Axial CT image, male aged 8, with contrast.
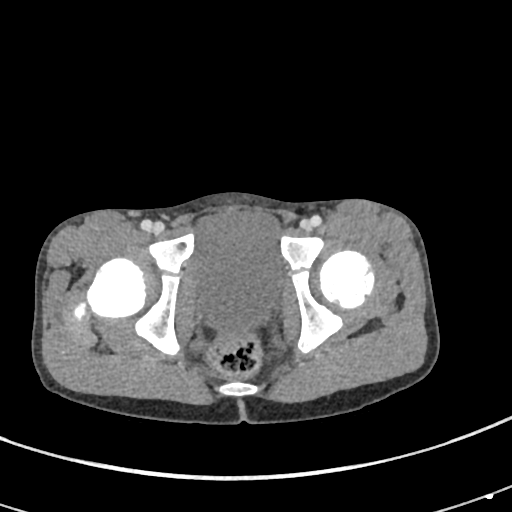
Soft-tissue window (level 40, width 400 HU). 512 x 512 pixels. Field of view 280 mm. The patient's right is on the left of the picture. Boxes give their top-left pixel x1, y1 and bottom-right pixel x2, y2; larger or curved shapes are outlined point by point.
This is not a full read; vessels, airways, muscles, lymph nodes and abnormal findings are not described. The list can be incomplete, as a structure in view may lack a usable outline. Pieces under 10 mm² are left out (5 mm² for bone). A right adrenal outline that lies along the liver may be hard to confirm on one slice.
On this slice:
| Structure | Location |
|---|---|
| Urinary bladder | outline [230, 211, 269, 212, 279, 224, 277, 294, 267, 321, 254, 330, 216, 329, 206, 324, 201, 315, 195, 223, 203, 216] |
| Rectum | outline [218, 331, 253, 333, 258, 336, 263, 346, 263, 364, 256, 376, 247, 380, 234, 381, 217, 377, 206, 369, 203, 363, 203, 354] |
| Right femoral head | x1=74 y1=301 x2=86 y2=321; outline [115, 258, 125, 258, 131, 261, 141, 270, 144, 277, 145, 300, 143, 306, 137, 312, 123, 317, 99, 315, 92, 310, 87, 300, 87, 292, 94, 280, 96, 271, 101, 265] |
| Left femoral head | outline [345, 250, 361, 253, 371, 264, 374, 275, 373, 288, 370, 295, 362, 304, 355, 307, 343, 307, 332, 303, 323, 295, 320, 287, 320, 269, 323, 263, 333, 254] |
| Other bones | outline [187, 234, 193, 237, 193, 249, 175, 274, 178, 283, 173, 313, 173, 329, 178, 349, 175, 353, 169, 354, 158, 349, 138, 334, 136, 323, 158, 301, 162, 293, 162, 278, 170, 273, 159, 267, 150, 252, 150, 247, 155, 243, 172, 240]; x1=221 y1=382 x2=255 y2=395; outline [285, 236, 318, 238, 322, 242, 320, 251, 306, 269, 307, 283, 311, 296, 320, 305, 341, 319, 341, 326, 335, 332, 306, 352, 298, 346, 302, 318, 292, 279, 296, 271, 282, 254, 282, 238] |
| Outer skin contour | outline [222, 192, 244, 192, 294, 203, 360, 198, 384, 204, 404, 214, 423, 241, 435, 303, 439, 349, 430, 371, 408, 389, 362, 409, 324, 419, 275, 425, 190, 425, 148, 421, 86, 407, 53, 393, 40, 380, 32, 359, 34, 278, 40, 251, 49, 234, 65, 220, 84, 212, 106, 208, 157, 209] |